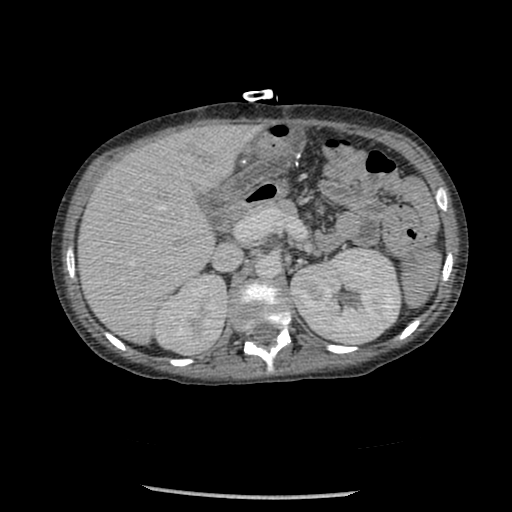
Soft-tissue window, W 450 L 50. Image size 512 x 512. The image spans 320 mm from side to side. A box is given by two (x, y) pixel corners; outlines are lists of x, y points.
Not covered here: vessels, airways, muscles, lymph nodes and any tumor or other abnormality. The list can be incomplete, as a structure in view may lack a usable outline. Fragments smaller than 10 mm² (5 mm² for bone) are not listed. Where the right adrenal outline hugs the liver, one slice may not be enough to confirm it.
Transverse CT slice, 12 y, male, IV and oral contrast given.
Structures:
- Liver: outline (222, 124) (263, 127) (236, 153) (231, 172) (222, 182) (210, 190) (192, 189) (214, 235) (211, 255) (202, 269) (160, 301) (153, 316) (148, 343) (125, 339) (97, 317) (82, 290) (78, 242) (88, 202) (102, 176) (133, 151) (189, 128)
- Right kidney: outline (206, 274) (219, 276) (227, 291) (226, 317) (219, 337) (206, 350) (194, 355) (184, 355) (163, 347) (155, 334) (155, 320) (160, 306) (186, 283)
- Small intestine: outline (301, 125) (305, 129) (306, 142) (300, 157) (293, 166) (280, 175) (269, 175) (250, 185) (237, 197) (225, 202) (214, 219) (209, 219) (194, 190) (212, 192) (249, 165) (286, 153) (297, 142); outline (373, 147) (397, 162) (402, 177) (415, 174) (421, 178) (437, 211) (437, 239) (426, 243) (424, 224) (418, 210) (398, 195) (382, 191) (379, 197) (384, 209) (377, 241) (361, 245) (347, 240) (339, 248) (323, 254) (316, 246) (314, 230) (332, 232) (336, 227) (336, 215) (342, 208) (322, 193) (320, 180) (326, 178) (345, 186) (355, 183) (364, 172) (368, 150)
- Duodenum: outline (266, 180) (272, 180) (275, 184) (277, 189) (277, 197) (271, 201) (262, 203) (246, 211) (228, 229) (224, 231) (218, 229) (216, 226) (218, 218) (226, 206) (241, 197) (254, 186)
- Large intestine: (245, 122)-(295, 158); (321, 135)-(365, 182); outline (397, 204) (405, 204) (415, 210) (421, 223) (422, 244) (433, 246) (441, 252) (439, 270) (433, 289) (426, 300) (415, 308) (410, 308) (406, 302) (402, 279) (402, 260) (390, 249) (382, 235) (384, 214) (390, 206)
- Spinal canal: (251, 322)-(277, 341)
- Stomach: (276, 179)-(290, 196)
- Pancreas: (276, 198)-(297, 217)
- Left kidney: outline (354, 247) (374, 250) (390, 261) (399, 287) (400, 310) (395, 321) (375, 338) (346, 344) (319, 334) (306, 322) (292, 299) (290, 280) (298, 270) (328, 262) (340, 251)
- Bones: (66, 250)-(73, 277); (106, 333)-(125, 349); (171, 359)-(191, 366); (244, 284)-(275, 303); outline (286, 312) (289, 316) (289, 321) (286, 324) (286, 328) (290, 341) (277, 351) (271, 360) (271, 369) (269, 369) (269, 366) (264, 359) (255, 354) (248, 354) (244, 351) (244, 346) (245, 343) (248, 341) (269, 353) (271, 348) (277, 345) (277, 337) (284, 328) (284, 326) (282, 323) (273, 321) (268, 317) (273, 314) (277, 315); (328, 345)-(356, 353); (400, 320)-(419, 339); (436, 189)-(446, 210); (443, 254)-(452, 280)
- Skin surface: outline (223, 102) (324, 104) (367, 110) (404, 125) (431, 149) (449, 175) (461, 201) (467, 225) (468, 251) (465, 276) (455, 306) (425, 342) (372, 371) (352, 377) (193, 385) (127, 371) (99, 356) (84, 341) (60, 303) (50, 257) (54, 221) (72, 178) (97, 148) (124, 130) (159, 116)